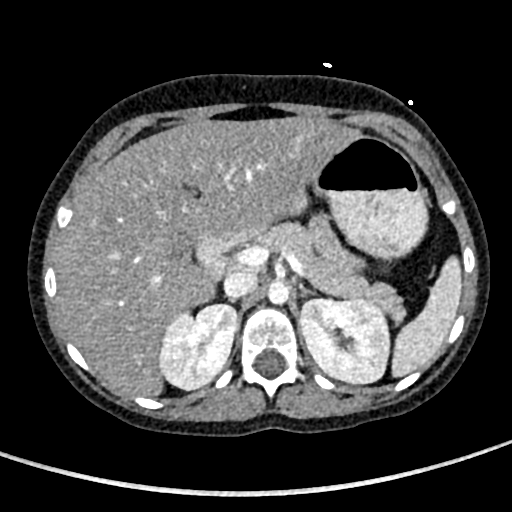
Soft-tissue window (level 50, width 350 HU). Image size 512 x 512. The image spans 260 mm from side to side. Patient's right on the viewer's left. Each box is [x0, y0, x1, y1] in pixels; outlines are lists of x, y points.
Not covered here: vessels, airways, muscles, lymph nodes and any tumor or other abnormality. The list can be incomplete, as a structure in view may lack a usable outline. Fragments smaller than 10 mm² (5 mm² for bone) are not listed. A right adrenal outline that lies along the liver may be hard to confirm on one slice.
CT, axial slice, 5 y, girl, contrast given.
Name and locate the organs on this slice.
[{"structure": "liver", "location": ["outline 294,117 334,120 349,124 359,132 329,153 312,176 292,188 288,214 267,229 261,231 257,225 210,229 194,242 191,259 213,282 214,294 211,299 180,311 166,326 157,355 161,391 152,396 138,396 110,384 91,367 78,349 59,298 59,266 64,241 78,200 89,180 123,150 178,126 201,121 241,122"]},
{"structure": "right kidney", "location": ["outline 216,304 227,304 236,313 235,332 227,358 218,373 200,387 191,390 176,387 164,377 160,369 159,352 164,333 177,315 189,310 195,316 204,307"]},
{"structure": "duodenum", "location": ["outline 253,226 259,229 258,234 234,246 228,252 227,255 232,261 227,266 224,275 218,281 214,282 211,276 194,261 192,256 193,247 206,232 241,229"]},
{"structure": "vertebral canal", "location": ["[254, 348, 284, 378]"]},
{"structure": "pancreas", "location": ["outline 285,222 296,222 308,230 313,251 318,256 329,258 360,274 371,286 378,280 394,288 395,293 402,298 406,310 399,325 396,327 392,318 367,297 349,299 327,293 313,285 292,248 274,252 256,241 263,233"]},
{"structure": "stomach", "location": ["outline 359,135 374,136 395,147 412,164 419,177 427,203 428,226 420,244 404,257 376,257 349,245 326,200 313,189 310,190 306,213 300,217 291,214 293,190 311,180 331,154"]},
{"structure": "left kidney", "location": ["outline 313,298 335,301 365,298 380,309 387,323 389,351 383,373 377,380 363,384 343,381 331,377 317,364 300,326 302,307"]},
{"structure": "small bowel", "location": ["outline 316,214 322,214 327,217 330,227 335,234 339,244 343,248 366,260 366,267 364,271 360,272 352,269 331,257 322,255 316,250 308,225 309,219"]},
{"structure": "spleen", "location": ["outline 452,256 457,259 459,265 460,298 445,339 427,363 409,373 395,377 392,375 392,364 396,338 424,309 446,262"]},
{"structure": "bone", "location": ["[45, 268, 56, 296]", "[58, 207, 72, 226]", "[68, 344, 87, 369]", "[136, 398, 161, 408]", "[216, 371, 231, 387]", "outline 266,309 284,315 291,326 296,353 294,368 298,374 292,382 279,384 271,395 260,383 256,381 249,382 244,377 242,363 243,336 247,322 255,313 with a hole 265,347 275,347 284,355 289,366 273,380 262,377 251,366 254,357", "[315, 375, 333, 389]", "[396, 373, 418, 390]", "[443, 201, 454, 213]", "[449, 316, 463, 341]", "[464, 248, 474, 271]"]},
{"structure": "body surface (skin)", "location": ["outline 203,74 316,74 366,83 409,106 446,149 481,216 489,253 489,294 481,327 469,353 449,382 427,401 401,415 337,433 304,435 266,431 231,439 176,437 142,431 99,408 80,394 55,364 36,327 28,294 30,238 46,190 83,134 111,106 150,86"]}]